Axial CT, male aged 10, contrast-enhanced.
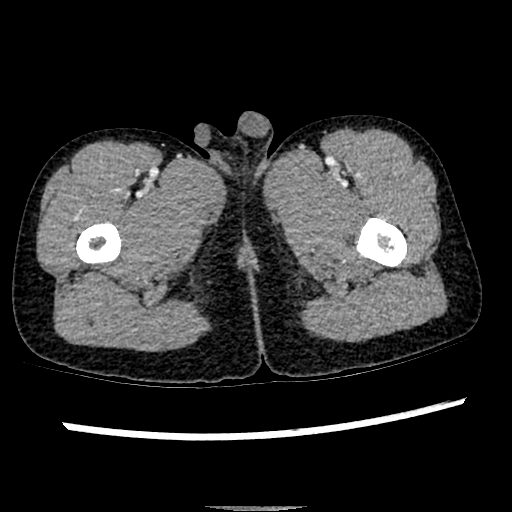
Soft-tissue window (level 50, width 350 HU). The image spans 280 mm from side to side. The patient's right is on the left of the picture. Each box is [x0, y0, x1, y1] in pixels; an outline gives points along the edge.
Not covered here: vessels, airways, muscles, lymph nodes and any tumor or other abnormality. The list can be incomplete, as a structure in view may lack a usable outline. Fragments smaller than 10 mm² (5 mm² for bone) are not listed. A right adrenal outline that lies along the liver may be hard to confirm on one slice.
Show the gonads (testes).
At [195, 123, 210, 145]; [238, 112, 269, 135].
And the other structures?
- Skeleton: [75, 223, 120, 263]; [356, 218, 406, 266]
- Outer skin contour: outline 248,113 263,116 279,136 318,120 356,114 391,118 420,134 445,170 477,265 481,306 474,326 461,337 416,355 316,377 287,377 260,371 243,379 215,383 147,383 77,371 36,355 23,340 15,322 12,275 26,201 47,160 72,139 96,130 142,128 184,139 194,133 192,129 199,121 226,130